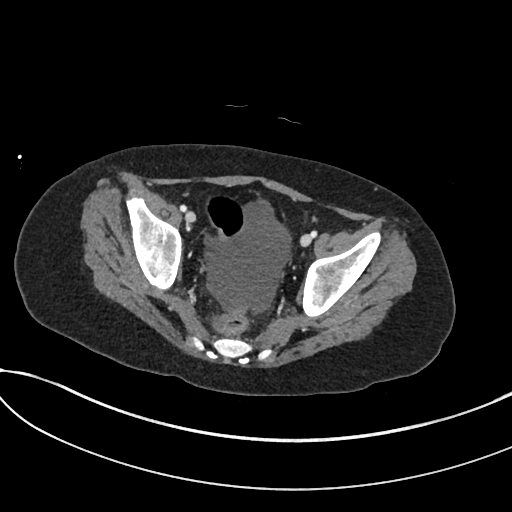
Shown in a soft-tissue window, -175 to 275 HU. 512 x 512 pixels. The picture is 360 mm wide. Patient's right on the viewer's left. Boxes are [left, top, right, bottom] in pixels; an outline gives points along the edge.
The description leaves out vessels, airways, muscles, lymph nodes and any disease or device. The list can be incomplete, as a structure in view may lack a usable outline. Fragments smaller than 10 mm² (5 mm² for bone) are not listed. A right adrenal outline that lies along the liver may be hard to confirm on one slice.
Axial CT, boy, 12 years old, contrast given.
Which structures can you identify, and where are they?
| Label | Position |
|---|---|
| Large intestine | [206, 195, 243, 238]; 6.2 cm² |
| Rectum | [212, 308, 248, 337]; 4.2 cm² |
| Bones | outline 132,198 141,198 146,207 157,218 175,228 179,234 181,251 177,272 171,285 164,289 150,283 136,257 132,225 126,203; [194, 338, 202, 349]; [207, 352, 216, 358]; [214, 339, 250, 356]; [239, 358, 248, 363]; [259, 350, 270, 358]; outline 374,232 379,234 379,243 357,279 323,313 309,316 304,311 302,303 305,280 310,266 316,260 338,255 351,249 361,239 |
| Skin surface | outline 155,144 225,144 313,160 361,176 408,202 434,234 453,288 453,322 433,360 411,375 349,393 317,392 298,397 233,395 126,367 37,321 22,299 14,269 18,237 31,209 55,182 80,166 119,150 |